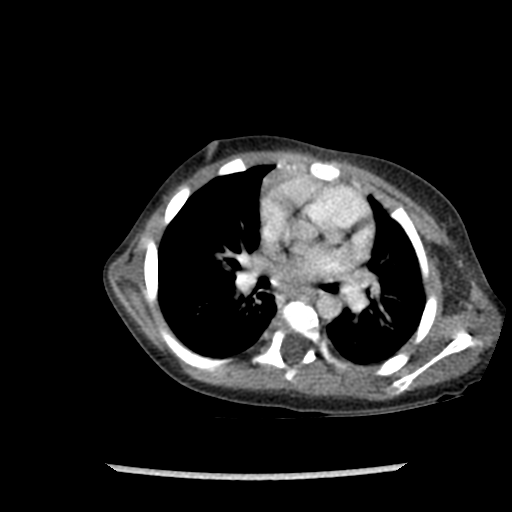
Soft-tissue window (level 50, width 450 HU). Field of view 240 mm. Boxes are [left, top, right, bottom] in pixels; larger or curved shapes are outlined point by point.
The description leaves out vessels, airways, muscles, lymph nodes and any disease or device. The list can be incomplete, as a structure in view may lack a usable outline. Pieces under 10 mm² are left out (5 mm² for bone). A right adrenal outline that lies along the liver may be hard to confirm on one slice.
CT, axial slice, 2 y, male, IV contrast given.
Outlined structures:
Right lung: outline 255,166 270,168 261,179 257,195 257,245 249,251 240,238 238,250 222,243 221,249 214,250 211,256 217,267 235,278 231,300 239,301 236,311 242,315 243,323 254,314 256,307 262,305 261,294 272,297 275,311 248,347 222,356 204,355 190,348 174,332 162,311 158,296 160,244 168,225 195,192 219,176 245,172. The thymus is at [262, 169, 297, 191]. The heart is at outline 312,181 340,182 361,193 371,210 374,233 367,256 355,269 323,281 305,282 286,275 272,263 264,248 263,229 268,211 282,191. The spinal canal is at [283, 335, 305, 360]. Esophagus at [286, 285, 312, 298]. Left lung at outline 372,200 401,228 411,245 417,262 423,308 414,330 392,353 361,363 338,350 327,327 346,310 351,315 349,322 354,326 364,311 373,315 375,309 379,326 383,330 395,330 394,319 386,310 383,299 401,300 393,293 383,292 380,276 369,266 378,227 with a hole 388,249 392,260 400,266 399,268 391,264 379,264. Bones: [144, 242, 157, 299]; [164, 188, 188, 222]; outline 165,335 168,335 190,353 215,362 217,364 216,366 213,370 209,370 188,363 170,346 164,337; [220, 158, 245, 173]; outline 278,331 280,331 283,334 281,344 279,347 279,354 284,365 282,367 278,367 272,364 255,361 256,358 265,354 268,351 272,344 274,335; [283, 302, 318, 340]; [286, 371, 294, 379]; [303, 350, 315, 363]; [310, 163, 339, 180]; [322, 344, 329, 359]; [379, 354, 406, 375]; outline 400,207 403,209 413,224 421,242 428,267 427,273 423,271 418,254 405,229 392,216 392,213; outline 460,331 463,331 470,336 471,340 474,343 459,351 449,353 436,360 414,377 407,387 404,389 400,390 397,386 393,384 394,382 401,379 404,376 409,375 419,368 421,368 437,356 455,339 455,335; [417, 299, 436, 341]. Skin surface at outline 250,135 286,137 387,160 424,179 450,202 502,308 493,349 471,385 456,395 412,409 373,415 329,416 245,405 205,395 175,380 146,353 110,300 104,282 106,264 154,194 181,164 215,141.